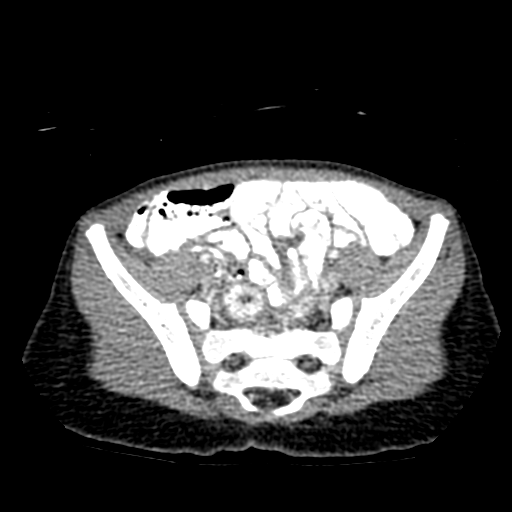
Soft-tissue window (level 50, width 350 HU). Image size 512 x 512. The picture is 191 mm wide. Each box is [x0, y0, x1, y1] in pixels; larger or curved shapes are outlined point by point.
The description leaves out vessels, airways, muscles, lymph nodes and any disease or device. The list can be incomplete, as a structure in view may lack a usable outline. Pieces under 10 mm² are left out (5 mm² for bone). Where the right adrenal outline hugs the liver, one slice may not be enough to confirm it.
Axial CT image, 2 y, boy, with intravenous and oral contrast.
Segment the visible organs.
- Small bowel: outline 255,178 361,180 385,193 408,213 413,222 413,238 408,245 386,257 376,255 361,244 348,245 323,276 314,319 303,323 282,321 270,312 264,289 250,281 248,268 241,259 217,256 202,263 188,249 188,244 196,238 239,225 228,207 236,195 238,183
- Large bowel: outline 223,181 233,181 236,184 227,206 236,225 198,235 164,256 157,256 142,247 134,248 128,243 124,236 128,218 134,208 147,197 164,188 202,187; [210, 259, 265, 325]
- Bone: outline 94,224 103,227 115,256 150,295 161,303 175,304 200,366 199,377 194,385 187,384 176,375 150,325 106,275 86,235; [185, 299, 209, 329]; outline 235,329 250,330 266,338 281,334 285,329 290,332 295,329 333,332 340,349 339,359 334,364 325,363 310,353 290,360 308,376 324,370 329,388 307,398 299,409 276,415 275,410 289,405 302,392 290,387 247,386 241,393 255,409 245,409 236,396 220,391 213,383 220,371 235,374 254,358 245,351 232,351 212,363 202,351 210,331; [330, 297, 352, 329]; outline 434,214 440,214 448,223 429,273 390,321 367,371 356,381 347,381 342,367 348,342 361,309 362,298 378,296 402,275 420,251
- Body surface (skin): outline 251,158 310,158 358,166 439,196 459,213 469,232 493,302 497,333 487,363 472,391 451,420 425,443 389,453 339,459 296,458 252,451 204,457 155,453 103,443 77,433 58,417 39,391 26,364 25,347 66,238 80,216 98,202 146,180 207,164